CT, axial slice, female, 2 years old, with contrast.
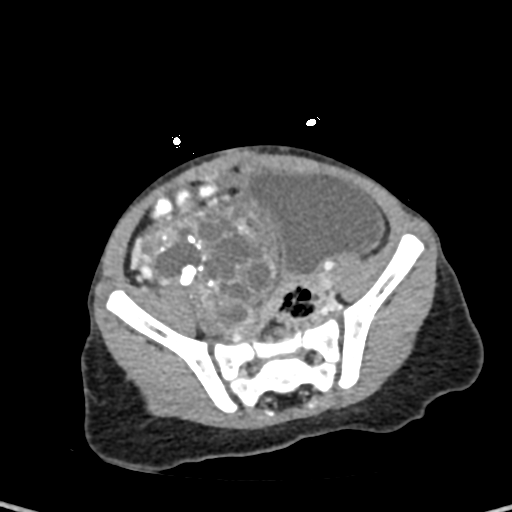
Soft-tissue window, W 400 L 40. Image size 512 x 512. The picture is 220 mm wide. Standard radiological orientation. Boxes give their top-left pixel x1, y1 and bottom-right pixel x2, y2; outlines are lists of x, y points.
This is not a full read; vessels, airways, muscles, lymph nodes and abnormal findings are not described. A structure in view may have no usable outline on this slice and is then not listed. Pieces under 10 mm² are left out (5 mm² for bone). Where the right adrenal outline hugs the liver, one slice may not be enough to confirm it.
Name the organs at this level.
Small intestine, large intestine and urinary bladder.
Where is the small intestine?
Outline [223, 171, 237, 172, 240, 175, 238, 183, 229, 189, 189, 207, 171, 211, 156, 219, 148, 218, 147, 216, 150, 208, 160, 196, 171, 192, 182, 184, 203, 182]; about 3.4 cm² on this slice.
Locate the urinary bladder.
Outline [252, 164, 296, 172, 325, 172, 345, 178, 363, 190, 380, 210, 385, 223, 381, 240, 366, 254, 328, 259, 313, 277, 284, 278, 281, 274, 280, 240, 248, 190, 246, 170]; about 19.2 cm² on this slice.
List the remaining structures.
- Large intestine: outline [285, 281, 307, 282, 317, 286, 321, 291, 322, 299, 319, 310, 312, 319, 303, 325, 279, 321, 272, 317, 268, 311, 268, 303, 272, 294, 276, 287]; about 3.6 cm² on this slice
- Skeleton: outline [116, 290, 121, 290, 136, 305, 175, 332, 206, 344, 207, 353, 215, 372, 228, 397, 236, 406, 234, 411, 226, 412, 219, 408, 193, 370, 174, 351, 138, 331, 107, 308, 106, 304, 110, 295]; outline [331, 319, 337, 324, 339, 357, 334, 363, 332, 383, 327, 390, 323, 391, 311, 382, 301, 383, 288, 391, 268, 389, 250, 406, 232, 389, 231, 381, 222, 375, 214, 351, 216, 344, 274, 344, 291, 339, 298, 332, 302, 336, 306, 330] with a hole [300, 346, 316, 349, 326, 361, 319, 366, 310, 367, 297, 358, 275, 359, 266, 363, 252, 379, 237, 377, 238, 367, 246, 360, 292, 352]; outline [405, 234, 415, 236, 422, 243, 423, 249, 406, 274, 376, 310, 365, 337, 358, 377, 351, 386, 343, 388, 338, 382, 342, 374, 344, 311, 362, 298, 377, 281]
- Outer skin contour: outline [266, 144, 302, 148, 345, 163, 381, 184, 426, 220, 455, 273, 479, 333, 483, 352, 479, 372, 465, 387, 440, 398, 410, 423, 390, 431, 338, 431, 266, 453, 213, 459, 159, 472, 137, 471, 109, 463, 96, 454, 86, 437, 81, 376, 81, 357, 88, 329, 89, 291, 105, 244, 130, 203, 153, 181, 178, 164, 219, 150]